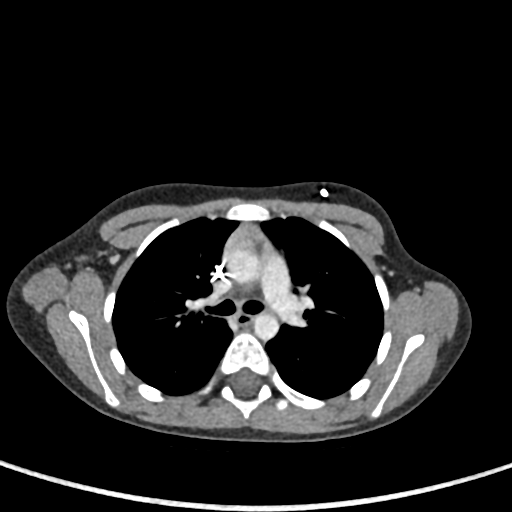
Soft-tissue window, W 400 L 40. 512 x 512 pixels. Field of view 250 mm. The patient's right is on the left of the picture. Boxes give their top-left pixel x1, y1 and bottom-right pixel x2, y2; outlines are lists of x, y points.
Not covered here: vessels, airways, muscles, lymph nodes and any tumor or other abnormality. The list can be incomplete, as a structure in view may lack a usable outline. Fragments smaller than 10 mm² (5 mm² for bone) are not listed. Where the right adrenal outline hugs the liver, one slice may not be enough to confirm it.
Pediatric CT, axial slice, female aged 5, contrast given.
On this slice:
[{"structure": "right lung", "location": ["outline [199, 218, 235, 223, 209, 271, 210, 291, 198, 297, 186, 297, 182, 311, 153, 320, 176, 318, 173, 327, 178, 328, 183, 317, 201, 313, 205, 317, 223, 320, 231, 331, 231, 337, 202, 385, 186, 393, 167, 393, 146, 382, 130, 368, 118, 346, 112, 315, 118, 291, 144, 251, 167, 230]"]},
{"structure": "thymus", "location": ["outline [245, 221, 250, 222, 261, 231, 268, 240, 271, 246, 271, 250, 262, 247, 245, 236, 239, 238, 231, 247, 226, 247, 226, 242, 228, 239, 237, 228]"]},
{"structure": "vertebral canal", "location": ["outline [242, 369, 249, 369, 253, 371, 259, 378, 259, 388, 257, 392, 252, 396, 241, 397, 236, 395, 233, 390, 232, 378, 236, 372]"]},
{"structure": "esophagus", "location": ["x1=235 y1=314 x2=253 y2=328"]},
{"structure": "left lung", "location": ["outline [287, 218, 308, 222, 336, 238, 352, 252, 371, 275, 381, 303, 383, 323, 375, 354, 350, 387, 330, 397, 313, 397, 291, 387, 280, 376, 266, 349, 284, 325, 307, 328, 309, 319, 306, 314, 316, 309, 308, 293, 312, 285, 294, 282, 286, 251, 274, 242, 263, 226, 271, 220]"]},
{"structure": "bone", "location": ["outline [71, 312, 80, 314, 87, 321, 90, 348, 99, 373, 117, 400, 117, 403, 114, 405, 109, 403, 106, 399, 104, 387, 99, 380, 100, 379, 98, 377, 98, 374, 92, 364, 87, 343, 81, 332, 71, 320]", "x1=104 y1=294 x2=114 y2=319", "x1=110 y1=350 x2=123 y2=372", "outline [171, 221, 175, 221, 176, 223, 161, 231, 140, 252, 138, 251, 143, 241, 151, 232, 159, 226]", "x1=139 y1=385 x2=160 y2=401", "outline [242, 334, 248, 334, 252, 336, 259, 343, 267, 359, 267, 370, 264, 373, 259, 373, 247, 366, 243, 366, 229, 373, 225, 372, 222, 369, 222, 364, 229, 347, 235, 338]", "outline [265, 386, 269, 390, 269, 395, 265, 399, 260, 401, 247, 415, 245, 415, 238, 407, 223, 395, 223, 390, 225, 388, 228, 388, 235, 399, 242, 402, 253, 402, 258, 398, 261, 389]", "outline [241, 204, 253, 204, 259, 206, 266, 211, 267, 215, 263, 219, 231, 218, 229, 216, 229, 212, 231, 209]", "outline [276, 375, 284, 384, 292, 390, 317, 400, 321, 404, 318, 407, 309, 409, 293, 403, 286, 397, 274, 382, 274, 376]", "x1=321 y1=222 x2=345 y2=241", "x1=351 y1=380 x2=368 y2=398", "outline [418, 334, 423, 337, 422, 342, 412, 350, 405, 358, 401, 367, 399, 377, 395, 381, 382, 403, 379, 413, 377, 415, 374, 415, 373, 413, 378, 407, 395, 376, 398, 366, 403, 358, 404, 349, 407, 341, 412, 336]", "x1=376 y1=278 x2=389 y2=306", "x1=378 y1=333 x2=391 y2=361"]},
{"structure": "body surface (skin)", "location": ["outline [298, 182, 343, 184, 371, 197, 385, 211, 406, 249, 416, 259, 448, 278, 467, 303, 470, 332, 463, 351, 439, 385, 399, 419, 360, 435, 311, 443, 222, 442, 159, 433, 114, 419, 85, 403, 49, 372, 14, 331, 5, 304, 19, 271, 37, 254, 121, 196, 140, 188, 168, 183, 273, 186]"]}]